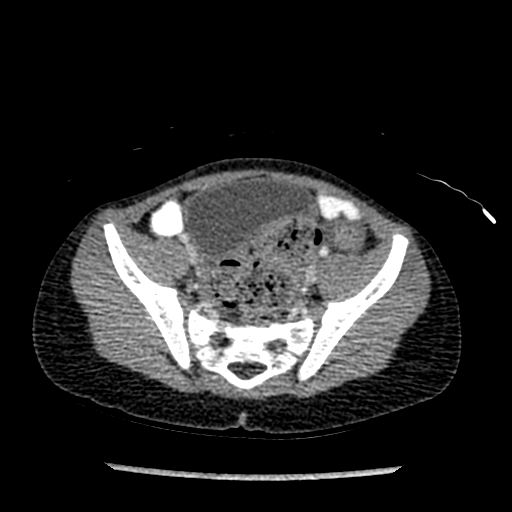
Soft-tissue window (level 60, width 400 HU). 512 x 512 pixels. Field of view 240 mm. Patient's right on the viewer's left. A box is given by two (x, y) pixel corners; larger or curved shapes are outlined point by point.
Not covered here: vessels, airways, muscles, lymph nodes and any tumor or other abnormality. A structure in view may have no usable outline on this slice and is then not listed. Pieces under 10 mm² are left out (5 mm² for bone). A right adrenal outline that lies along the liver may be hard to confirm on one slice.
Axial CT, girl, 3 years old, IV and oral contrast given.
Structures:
The small intestine is at (148, 198)-(181, 235); (317, 193)-(361, 217); about 4.0 cm² on this slice. Urinary bladder: outline (251, 176) (294, 182) (310, 192) (313, 207) (271, 222) (237, 251) (213, 257) (196, 254) (186, 232) (184, 208) (187, 202) (209, 186); about 15.1 cm² on this slice. The large intestine is at outline (312, 212) (327, 220) (343, 216) (362, 222) (367, 231) (363, 247) (356, 252) (345, 253) (322, 244) (315, 257) (311, 291) (292, 305) (282, 321) (270, 325) (248, 325) (222, 319) (198, 289) (195, 280) (197, 267) (208, 260) (237, 254) (273, 224); about 23.3 cm² on this slice. Skeleton: outline (110, 223) (113, 224) (127, 254) (141, 272) (152, 282) (176, 291) (183, 314) (181, 325) (184, 328) (188, 344) (189, 365) (186, 368) (176, 360) (145, 306) (119, 276) (105, 237) (104, 225); outline (396, 234) (408, 242) (393, 283) (364, 310) (324, 362) (305, 379) (301, 379) (299, 373) (310, 350) (305, 349) (300, 354) (291, 351) (282, 338) (265, 341) (263, 349) (275, 355) (288, 352) (295, 361) (284, 372) (249, 388) (231, 383) (218, 372) (205, 367) (197, 357) (188, 331) (191, 310) (214, 323) (216, 329) (208, 336) (207, 343) (213, 350) (228, 348) (234, 342) (224, 330) (228, 326) (268, 328) (298, 322) (305, 317) (314, 324) (307, 345) (310, 349) (328, 303) (352, 298) (377, 275) (388, 258) with a hole (245, 358) (260, 361) (268, 368) (250, 380) (241, 380) (226, 366) (230, 361). Outer skin contour: outline (236, 157) (294, 160) (330, 172) (402, 218) (427, 240) (451, 282) (461, 325) (457, 368) (441, 392) (416, 405) (342, 427) (307, 433) (271, 434) (206, 430) (150, 421) (68, 393) (50, 380) (34, 349) (33, 314) (46, 269) (73, 228) (102, 204) (135, 194) (203, 164).